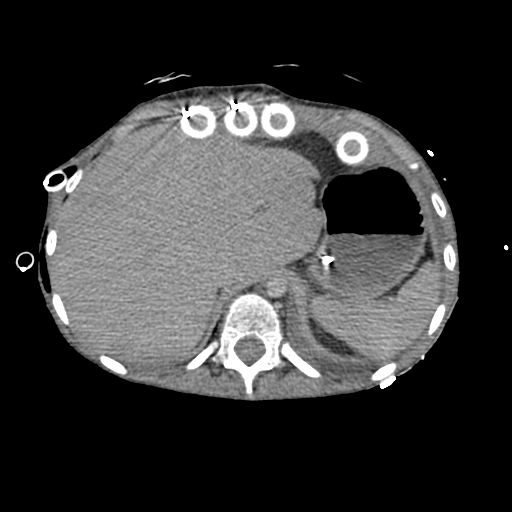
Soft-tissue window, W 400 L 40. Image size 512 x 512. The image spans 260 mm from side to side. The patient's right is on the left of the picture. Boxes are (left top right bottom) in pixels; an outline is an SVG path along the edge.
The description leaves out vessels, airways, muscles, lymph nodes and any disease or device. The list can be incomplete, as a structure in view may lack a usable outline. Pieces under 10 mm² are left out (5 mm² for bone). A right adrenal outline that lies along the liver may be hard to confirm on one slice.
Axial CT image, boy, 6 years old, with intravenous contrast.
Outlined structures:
| Structure | Location |
|---|---|
| Spinal canal | (234 336 264 361) |
| Liver | outline M157 125L175 126L190 140L220 136L243 144L287 150L300 156L320 176L315 205L320 211L321 228L314 245L301 257L220 284L214 292L203 331L188 352L160 364L131 363L90 347L76 335L52 277V261L64 207L83 178L101 158L130 135Z |
| Spleen | outline M428 261L435 265L437 271L438 292L434 308L420 333L393 353L375 359L367 358L317 322L311 314L312 302L318 295L350 301L392 298Z |
| Stomach | outline M376 165L396 168L414 187L425 213V239L410 271L392 287L371 297H343L321 287L305 268L324 239L321 192L325 182L334 174Z |
| Skeleton | (46 231 56 254); (53 294 67 323); (67 171 81 192); (100 356 125 373); outline M214 343L216 344L211 352L197 367L191 369L188 368V365L192 360L202 351Z; outline M247 295L258 296L271 306L278 322L281 337L277 346L279 365L258 371L251 380L250 393L247 391L242 375L236 369L227 368L218 360L224 324L231 306L240 297Z with a hole M251 334L261 340L266 351L251 366H247L235 354L234 346L241 337Z; outline M284 344H287L301 359L312 367L319 375L316 377H312L299 369L282 353V347Z; (372 363 395 380); (429 305 444 333); (432 194 445 216); (444 245 455 269) |
| Outer skin contour | outline M237 84H266L301 98L367 112L401 133L424 158L437 179L455 225L459 262L457 298L449 319L431 348L415 365L390 383L346 394L282 400H237L182 393L135 383L109 373L76 351L54 322L45 299L40 252L47 189L52 177L80 150L142 102L178 88Z |